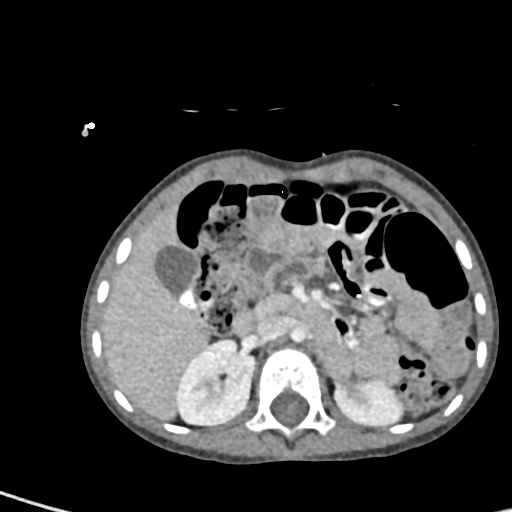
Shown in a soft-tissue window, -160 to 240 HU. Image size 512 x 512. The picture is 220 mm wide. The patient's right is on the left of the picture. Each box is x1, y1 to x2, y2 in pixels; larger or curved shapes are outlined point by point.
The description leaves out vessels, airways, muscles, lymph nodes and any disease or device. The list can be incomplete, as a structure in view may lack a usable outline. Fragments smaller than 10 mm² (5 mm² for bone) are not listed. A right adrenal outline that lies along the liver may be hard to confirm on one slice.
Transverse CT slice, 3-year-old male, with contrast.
Anatomy:
[{"structure": "liver", "location": ["outline [172, 203, 175, 203, 173, 225, 176, 240, 156, 248, 151, 268, 160, 287, 191, 317, 206, 342, 181, 372, 174, 395, 175, 416, 167, 421, 140, 409, 116, 385, 106, 359, 102, 330, 108, 301, 121, 270, 148, 225]"]},
{"structure": "gallbladder", "location": ["x1=153 y1=244 x2=198 y2=297"]},
{"structure": "large intestine", "location": ["outline [296, 178, 322, 185, 349, 183, 356, 188, 344, 196, 325, 192, 316, 199, 300, 193, 290, 194, 284, 199, 270, 195, 252, 198, 248, 212, 253, 235, 243, 253, 241, 265, 258, 280, 260, 291, 237, 315, 229, 336, 207, 336, 178, 300, 192, 285, 199, 270, 196, 253, 177, 238, 175, 212, 179, 200, 193, 185, 209, 179, 285, 184]", "outline [462, 300, 469, 302, 475, 330, 475, 352, 471, 365, 463, 377, 454, 381, 457, 388, 449, 401, 428, 412, 413, 413, 406, 408, 402, 396, 388, 380, 390, 368, 396, 357, 404, 351, 432, 357, 438, 315]"]},
{"structure": "right kidney", "location": ["outline [226, 339, 235, 342, 237, 353, 242, 358, 247, 355, 254, 358, 247, 403, 238, 415, 223, 423, 211, 426, 190, 424, 181, 417, 177, 406, 180, 380, 197, 354]"]},
{"structure": "duodenum", "location": ["x1=235 y1=310 x2=254 y2=337", "outline [294, 301, 302, 303, 313, 302, 328, 312, 330, 316, 331, 325, 336, 334, 335, 341, 330, 346, 326, 348, 318, 347, 317, 334, 314, 328, 301, 319, 286, 315, 291, 309]"]},
{"structure": "small intestine", "location": ["outline [367, 189, 392, 194, 441, 228, 465, 268, 469, 293, 436, 314, 431, 355, 402, 349, 382, 377, 343, 381, 331, 378, 316, 359, 317, 354, 331, 348, 337, 341, 332, 322, 334, 313, 352, 311, 340, 281, 330, 269, 320, 277, 302, 276, 283, 290, 262, 296, 260, 279, 243, 263, 255, 236, 249, 205, 261, 197, 285, 200, 297, 194, 318, 200, 329, 193, 345, 198]"]},
{"structure": "pancreas", "location": ["x1=254 y1=293 x2=291 y2=319"]},
{"structure": "spinal canal", "location": ["x1=272 y1=394 x2=306 y2=424"]},
{"structure": "left kidney", "location": ["outline [334, 380, 339, 382, 381, 380, 388, 383, 399, 396, 403, 406, 401, 417, 393, 423, 381, 426, 362, 425, 352, 421, 336, 404, 334, 399]"]},
{"structure": "bones", "location": ["x1=92 y1=332 x2=101 y2=355", "x1=97 y1=281 x2=108 y2=302", "x1=114 y1=390 x2=131 y2=411", "x1=116 y1=238 x2=131 y2=263", "x1=164 y1=424 x2=188 y2=433", "outline [286, 349, 304, 354, 315, 369, 321, 406, 325, 415, 334, 422, 325, 433, 321, 433, 316, 428, 298, 427, 306, 418, 310, 404, 304, 396, 292, 388, 289, 380, 269, 404, 272, 416, 289, 430, 289, 433, 287, 434, 280, 428, 254, 430, 246, 424, 258, 412, 260, 380, 266, 362, 274, 353]", "x1=391 y1=424 x2=412 y2=433", "x1=445 y1=395 x2=462 y2=415", "x1=456 y1=240 x2=471 y2=268", "x1=475 y1=294 x2=485 y2=313", "x1=477 y1=342 x2=486 y2=366"]},
{"structure": "skin surface", "location": ["outline [228, 149, 251, 149, 289, 160, 306, 160, 343, 150, 372, 151, 419, 173, 451, 204, 481, 250, 498, 313, 498, 344, 491, 375, 476, 402, 452, 428, 422, 446, 384, 457, 228, 464, 188, 457, 158, 447, 134, 433, 108, 408, 86, 369, 80, 333, 84, 297, 97, 260, 118, 225, 160, 180, 192, 159]"]}]